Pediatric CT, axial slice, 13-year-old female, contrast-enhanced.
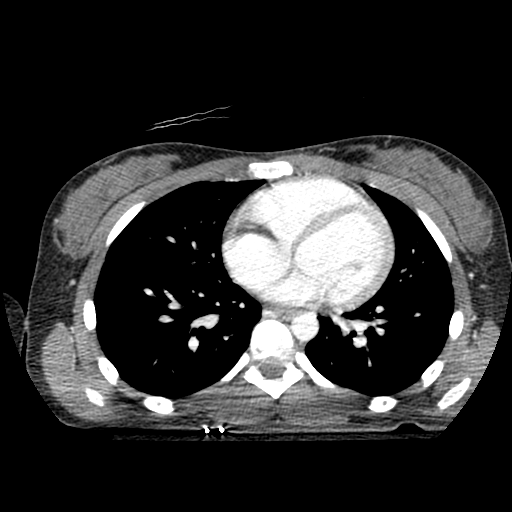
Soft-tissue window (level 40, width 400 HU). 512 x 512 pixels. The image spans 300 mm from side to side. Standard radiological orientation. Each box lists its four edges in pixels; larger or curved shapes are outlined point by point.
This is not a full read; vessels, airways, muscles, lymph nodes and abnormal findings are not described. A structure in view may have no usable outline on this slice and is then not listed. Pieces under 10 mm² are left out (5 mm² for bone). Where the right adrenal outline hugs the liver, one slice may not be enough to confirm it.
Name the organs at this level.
Spinal canal, right lung, left lung, heart, esophagus, right breast and left breast.
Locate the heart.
Outline (316, 174) (341, 180) (379, 209) (393, 238) (393, 259) (380, 286) (360, 305) (342, 312) (260, 301) (232, 280) (222, 256) (222, 240) (228, 220) (251, 193) (276, 180).
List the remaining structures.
- Spinal canal: left=257, top=356, right=283, bottom=378
- Right lung: outline (251, 180) (261, 182) (231, 210) (221, 230) (219, 243) (221, 263) (227, 276) (259, 305) (259, 318) (248, 331) (247, 346) (218, 379) (189, 393) (170, 397) (135, 387) (122, 377) (98, 337) (94, 297) (110, 247) (145, 208) (184, 186) (196, 182) with a hole (163, 235) (172, 235) (177, 243) (172, 244) with a hole (192, 239) (198, 244) (196, 251) (189, 243) with a hole (143, 287) (150, 287) (157, 297) (147, 296) (142, 291) with a hole (162, 287) (172, 293) (184, 308) (169, 310) (165, 306) (168, 300) with a hole (232, 299) (243, 301) (246, 306) (241, 310) (231, 302) with a hole (212, 311) (218, 312) (221, 319) (211, 330) (201, 328) (195, 332) (200, 346) (192, 353) (187, 348) (188, 324) (194, 317) with a hole (161, 313) (168, 313) (175, 319) (169, 324) (160, 324) (157, 317)
- Left lung: outline (370, 189) (394, 198) (420, 221) (445, 261) (453, 294) (447, 334) (439, 352) (412, 383) (397, 391) (381, 394) (365, 393) (329, 379) (306, 354) (308, 343) (320, 331) (322, 319) (336, 326) (343, 338) (350, 337) (355, 349) (364, 350) (368, 368) (373, 364) (367, 335) (383, 338) (386, 334) (384, 326) (390, 320) (379, 316) (386, 310) (381, 303) (367, 313) (372, 315) (367, 318) (352, 316) (378, 293) (396, 261) (394, 229) (369, 193)
- Esophagus: left=276, top=310, right=292, bottom=320
- Right breast: outline (148, 153) (177, 154) (182, 158) (183, 166) (119, 197) (95, 228) (87, 255) (74, 260) (60, 253) (52, 240) (51, 229) (54, 217) (62, 210) (67, 192) (116, 159)
- Left breast: outline (393, 144) (411, 144) (430, 150) (451, 161) (469, 178) (493, 214) (494, 236) (488, 253) (476, 255) (463, 244) (443, 207) (423, 186) (411, 179) (362, 164) (362, 157) (369, 150)
- Bones: left=83, top=300, right=95, bottom=329; left=86, top=388, right=103, bottom=405; left=98, top=357, right=117, bottom=384; outline (142, 202) (143, 205) (136, 214) (107, 244) (106, 242) (108, 235) (116, 222) (132, 206); left=144, top=397, right=172, bottom=413; outline (245, 353) (249, 356) (248, 362) (230, 379) (223, 381) (222, 379) (236, 365); outline (286, 362) (290, 362) (303, 375) (276, 398) (272, 397) (255, 384) (249, 382) (244, 377) (245, 373) (249, 368) (251, 366) (254, 366) (264, 379) (278, 380) (283, 376) (284, 372) (287, 369) (284, 364); left=250, top=161, right=292, bottom=178; left=251, top=319, right=293, bottom=359; outline (296, 352) (302, 353) (315, 370) (329, 381) (333, 385) (333, 387) (324, 387) (316, 383) (296, 361); left=369, top=397, right=395, bottom=411; outline (418, 210) (426, 214) (443, 235) (451, 253) (450, 261) (445, 257) (424, 224) (418, 213); outline (436, 361) (442, 362) (443, 366) (441, 371) (430, 384) (424, 386) (422, 375); outline (465, 378) (469, 378) (469, 384) (461, 396) (453, 403) (444, 408) (441, 408) (438, 403) (452, 388) (459, 384); left=449, top=311, right=463, bottom=339
- Skin surface: outline (371, 134) (418, 138) (454, 154) (491, 189) (505, 223) (511, 272) (501, 328) (477, 384) (445, 427) (420, 428) (406, 424) (393, 428) (78, 428) (64, 424) (56, 416) (29, 375) (14, 340) (6, 312) (6, 298) (11, 296) (21, 302) (27, 298) (42, 223) (50, 203) (66, 181) (109, 154) (141, 144) (192, 142) (252, 152) (284, 150)